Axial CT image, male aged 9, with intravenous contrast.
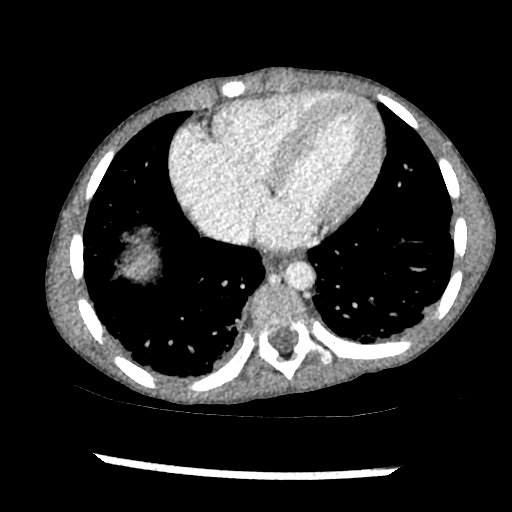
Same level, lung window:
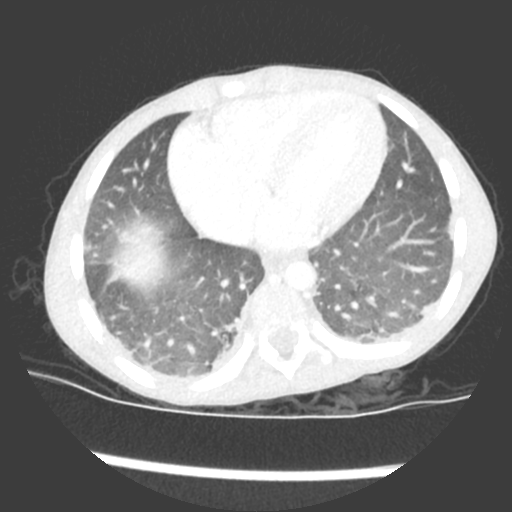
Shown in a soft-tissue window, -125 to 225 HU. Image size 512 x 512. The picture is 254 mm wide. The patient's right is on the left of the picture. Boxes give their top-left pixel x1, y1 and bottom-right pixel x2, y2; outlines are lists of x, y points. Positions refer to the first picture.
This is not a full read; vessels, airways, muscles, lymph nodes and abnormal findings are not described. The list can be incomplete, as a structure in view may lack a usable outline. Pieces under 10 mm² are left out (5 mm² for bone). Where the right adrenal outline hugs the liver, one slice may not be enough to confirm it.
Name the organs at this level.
Spinal canal, right lung, left lung, heart, esophagus and liver.
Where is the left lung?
Outline [379, 103, 419, 135, 439, 167, 451, 203, 448, 231, 453, 241, 453, 260, 443, 292, 436, 301, 423, 307, 422, 317, 416, 323, 388, 337, 378, 335, 364, 342, 359, 337, 353, 339, 339, 335, 323, 320, 312, 300, 317, 293, 314, 268, 317, 264, 308, 260, 308, 251, 333, 234, 361, 206, 378, 179, 387, 149, 386, 127, 378, 110].
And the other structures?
- Spinal canal: x1=269 y1=328 x2=297 y2=351
- Right lung: outline [186, 111, 190, 115, 177, 127, 167, 151, 167, 175, 175, 199, 201, 238, 256, 250, 265, 274, 247, 297, 241, 315, 225, 327, 236, 330, 232, 345, 217, 356, 210, 371, 181, 377, 167, 375, 151, 365, 139, 363, 100, 320, 84, 278, 84, 227, 90, 203, 110, 163, 126, 143, 155, 120, 173, 112] with a hole [143, 223, 159, 232, 162, 277, 155, 284, 146, 286, 132, 284, 121, 277, 111, 280, 115, 268, 112, 261, 123, 248, 119, 234]
- Heart: outline [326, 86, 351, 90, 367, 97, 383, 127, 381, 167, 355, 210, 324, 238, 302, 248, 255, 247, 220, 241, 200, 233, 182, 211, 169, 176, 170, 144, 180, 125, 197, 112, 225, 102]
- Esophagus: x1=263 y1=250 x2=306 y2=271
- Liver: x1=118 y1=228 x2=161 y2=283
- Bones: x1=69 y1=235 x2=83 y2=278; outline [81, 299, 85, 300, 89, 304, 101, 326, 101, 342, 99, 342, 90, 333, 90, 331, 84, 323, 78, 305, 78, 302]; outline [108, 152, 112, 152, 110, 161, 97, 187, 93, 193, 89, 197, 87, 197, 86, 189, 90, 178, 97, 165]; outline [117, 357, 126, 359, 147, 372, 151, 376, 154, 386, 148, 387, 132, 379, 117, 365, 115, 362, 115, 359]; outline [247, 333, 252, 338, 253, 346, 238, 373, 230, 380, 208, 390, 198, 391, 193, 389, 192, 386, 196, 382, 216, 372, 237, 353, 242, 346, 245, 335]; x1=223 y1=82 x2=244 y2=96; outline [298, 322, 304, 325, 308, 332, 309, 339, 325, 352, 328, 352, 330, 357, 326, 360, 325, 363, 323, 361, 323, 352, 318, 350, 317, 348, 310, 349, 304, 355, 299, 365, 294, 370, 291, 378, 289, 379, 280, 370, 259, 354, 259, 340, 260, 335, 264, 331, 266, 331, 268, 343, 278, 353, 283, 362, 288, 362, 292, 359, 295, 353, 294, 348, 298, 342, 299, 335, 297, 330, 292, 327, 292, 323, 295, 324]; outline [316, 321, 332, 335, 344, 341, 362, 345, 389, 342, 408, 342, 409, 345, 399, 354, 381, 358, 356, 359, 340, 357, 314, 334, 313, 325]; outline [379, 95, 385, 96, 404, 107, 412, 115, 417, 126, 414, 127, 410, 125, 396, 114, 380, 100, 378, 97]; outline [457, 272, 461, 273, 461, 282, 457, 295, 447, 312, 442, 317, 439, 317, 438, 309, 441, 299, 451, 278]; outline [442, 159, 447, 161, 456, 175, 459, 186, 459, 193, 456, 197, 452, 196, 449, 193, 446, 186, 439, 164, 440, 160]; x1=454 y1=218 x2=466 y2=255
- Skin surface: outline [279, 66, 341, 71, 368, 78, 388, 88, 430, 119, 458, 151, 485, 196, 495, 230, 489, 266, 454, 324, 424, 352, 395, 367, 321, 389, 234, 405, 181, 405, 137, 393, 84, 360, 63, 339, 52, 321, 46, 302, 46, 263, 62, 206, 95, 150, 120, 124, 142, 108, 201, 80]